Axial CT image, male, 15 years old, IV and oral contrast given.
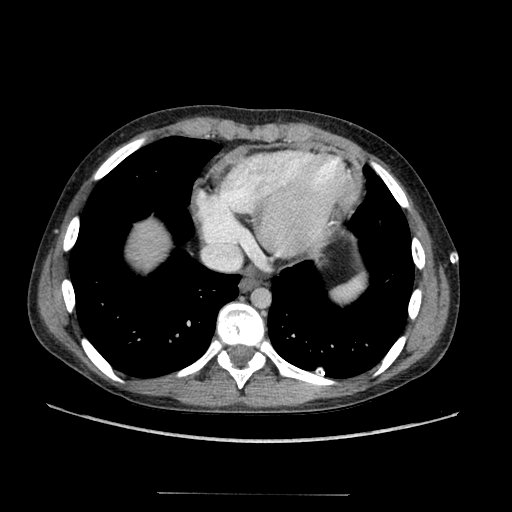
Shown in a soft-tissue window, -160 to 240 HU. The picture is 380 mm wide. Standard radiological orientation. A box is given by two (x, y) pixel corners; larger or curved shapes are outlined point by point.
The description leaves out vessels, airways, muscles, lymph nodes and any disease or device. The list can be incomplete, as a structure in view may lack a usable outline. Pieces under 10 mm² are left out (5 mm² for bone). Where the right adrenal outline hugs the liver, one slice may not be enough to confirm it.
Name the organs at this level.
Right lung, liver, heart, spinal canal, esophagus, left lung and spleen.
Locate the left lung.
Outline (366, 168) (370, 168) (385, 185) (405, 217) (409, 229) (413, 282) (403, 328) (383, 356) (360, 373) (333, 377) (326, 373) (322, 364) (303, 369) (286, 360) (275, 349) (268, 333) (268, 314) (274, 299) (272, 283) (283, 270) (308, 262) (321, 284) (325, 299) (335, 308) (350, 308) (368, 291) (372, 272) (362, 252) (361, 239) (350, 228) (351, 218) (368, 193); 83.3 cm².
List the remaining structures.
Right lung: outline (171, 136) (208, 140) (219, 145) (218, 151) (205, 162) (191, 185) (185, 206) (191, 220) (191, 232) (177, 243) (165, 219) (150, 211) (129, 224) (121, 242) (123, 266) (134, 278) (145, 281) (167, 263) (178, 248) (212, 272) (237, 274) (239, 280) (236, 296) (217, 310) (209, 344) (194, 361) (168, 373) (137, 377) (116, 368) (83, 331) (76, 310) (70, 257) (80, 233) (84, 207) (96, 185) (130, 155); 131.7 cm²
Liver: (124, 217)-(171, 272); 10.5 cm²
Heart: outline (286, 149) (336, 154) (345, 160) (349, 170) (347, 188) (316, 242) (302, 253) (279, 256) (249, 236) (234, 243) (206, 241) (198, 221) (198, 193) (203, 189) (214, 192) (242, 158); 65.8 cm²
Spinal canal: (227, 344)-(254, 364)
Esophagus: (238, 278)-(256, 292); 1.2 cm²
Spleen: outline (362, 271) (365, 271) (366, 274) (365, 287) (351, 301) (337, 302) (330, 296) (330, 292) (332, 289) (342, 284) (347, 284); 3.6 cm²
Bones: (61, 280)-(74, 311); (63, 218)-(78, 249); outline (83, 340) (86, 340) (107, 362) (114, 375) (120, 381) (113, 379) (105, 374) (89, 358) (82, 345); outline (136, 140) (142, 140) (142, 142) (137, 148) (123, 158) (107, 173) (98, 178) (95, 177) (100, 167) (112, 155) (124, 146); outline (215, 341) (217, 341) (220, 344) (220, 348) (199, 369) (186, 375) (178, 375) (179, 372) (183, 369) (199, 360) (208, 351); (218, 304)-(263, 345); outline (222, 351) (224, 351) (228, 355) (232, 367) (239, 370) (245, 369) (249, 366) (248, 363) (256, 352) (259, 352) (264, 357) (264, 362) (259, 368) (252, 372) (240, 388) (238, 387) (234, 377) (218, 361) (218, 356); outline (263, 342) (268, 343) (272, 349) (289, 364) (306, 372) (319, 375) (327, 380) (330, 380) (332, 383) (326, 385) (312, 384) (282, 374) (272, 359) (264, 351) (261, 350) (260, 347); outline (373, 163) (378, 165) (387, 172) (400, 187) (408, 202) (406, 206) (402, 206) (397, 201) (382, 177) (375, 169); outline (402, 337) (405, 339) (403, 346) (394, 360) (383, 371) (376, 373) (382, 365) (383, 360) (390, 349); (408, 290)-(421, 318); (412, 238)-(424, 268)
Skin surface: outline (204, 104) (262, 110) (304, 110) (339, 118) (372, 132) (409, 163) (441, 217) (455, 248) (459, 269) (459, 305) (453, 335) (441, 358) (429, 370) (386, 395) (333, 411) (291, 415) (181, 413) (142, 407) (112, 395) (81, 377) (43, 346) (30, 324) (28, 288) (40, 242) (68, 180) (86, 156) (125, 124) (160, 110)